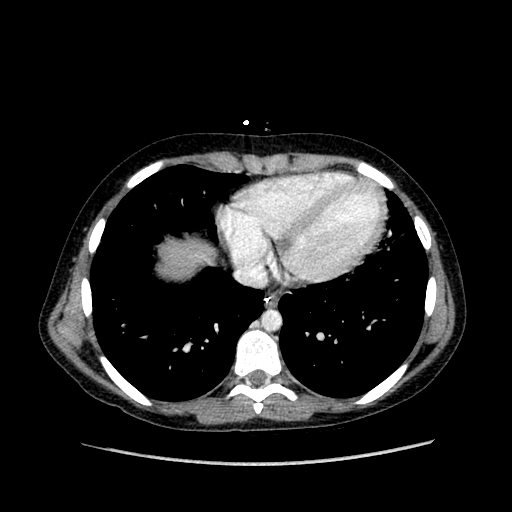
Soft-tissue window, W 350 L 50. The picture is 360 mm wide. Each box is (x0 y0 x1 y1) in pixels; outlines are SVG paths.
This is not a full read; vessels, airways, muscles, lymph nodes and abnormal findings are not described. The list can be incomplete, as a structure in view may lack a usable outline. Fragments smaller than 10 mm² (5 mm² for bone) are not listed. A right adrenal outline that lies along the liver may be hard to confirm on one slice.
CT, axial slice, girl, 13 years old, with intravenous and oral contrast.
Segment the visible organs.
| Label | Position |
|---|---|
| Right lung | outline M182 164L210 172L240 174L247 179L218 196L211 206L213 234L204 227L164 233L152 245L150 276L162 285L184 286L206 269L215 268L227 272L243 286L260 290L263 308L237 339L231 365L216 385L196 397L169 401L143 393L104 353L94 328L90 272L108 218L120 201L150 176Z with a hole M187 341L192 342V347L184 353L181 348Z |
| Liver | (154 234 216 283) |
| Heart | outline M326 169L363 175L382 190L387 218L383 233L372 250L346 272L313 283H271L243 275L230 261L222 240L219 213L226 199L243 186L264 178Z |
| Spinal canal | (248 370 267 386) |
| Esophagus | (262 292 276 306) |
| Left lung | outline M389 193L398 198L411 219L427 262L421 327L405 358L370 389L345 397L325 395L304 384L288 367L280 347L284 319L278 304L286 294L315 284L333 280L348 282L368 257L381 251L388 252L399 238L389 223L392 217L388 206Z with a hole M376 317L378 321L372 329L366 330L368 322Z with a hole M318 331L326 335L322 342L315 338Z |
| Bones | (81 279 91 315); outline M100 220H103L104 222L103 230L99 238L98 244L95 249L91 251L88 246L89 238L94 227Z; outline M102 358H105L116 371L149 402V404L146 405L136 401L119 387L106 371L101 361Z; outline M158 162L160 163V165L156 171L135 185H128V182L134 175L144 168Z; outline M273 383H278L281 386L290 390L295 396V399L292 400L279 392L271 393L260 402L262 404V408L259 413H257L253 407V405L257 402L255 400L242 393L234 395L230 394V392L237 385H247L252 389H259Z; (235 330 280 376); outline M361 163L366 164L382 173L388 178L392 186H383L374 179L361 173L358 170V166Z; outline M402 366H405L403 373L387 391L374 400L363 404L358 403L367 393Z; outline M416 217L421 219L430 234L431 241L429 247L427 248L423 245L416 230Z; (425 278 436 314) |
| Skin surface | outline M198 132H317L346 136L387 155L422 188L441 216L453 244L461 272L466 313L463 333L455 351L425 388L389 409L329 427L277 431H178L146 423L95 399L52 358L40 337V312L66 238L84 203L103 178L136 151L164 138Z |